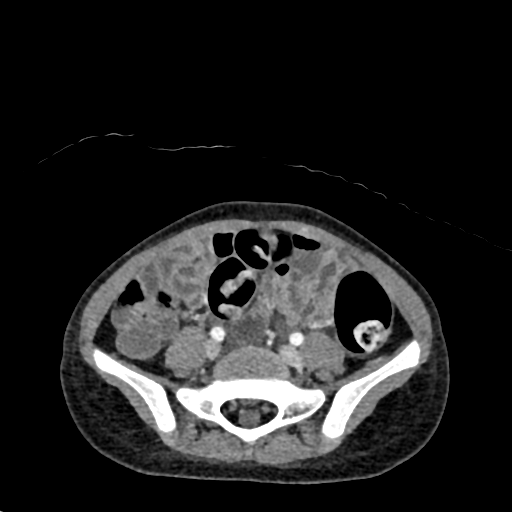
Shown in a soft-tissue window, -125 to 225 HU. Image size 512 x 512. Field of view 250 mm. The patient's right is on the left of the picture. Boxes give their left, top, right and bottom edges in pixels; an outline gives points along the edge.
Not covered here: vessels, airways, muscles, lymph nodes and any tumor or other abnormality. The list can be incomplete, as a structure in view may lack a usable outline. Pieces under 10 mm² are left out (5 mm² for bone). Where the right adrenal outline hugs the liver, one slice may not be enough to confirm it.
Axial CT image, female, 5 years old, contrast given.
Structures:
[{"structure": "small intestine", "location": ["outline (221, 230) (233, 231) (232, 252) (226, 257) (217, 259) (208, 270) (204, 284) (204, 300) (200, 307) (188, 309) (173, 292) (163, 288) (149, 295) (146, 292) (144, 283) (138, 275) (146, 262) (180, 243)", "outline (294, 232) (321, 241) (359, 264) (345, 267) (338, 274) (331, 293) (329, 320) (324, 324) (288, 324) (283, 315) (273, 309) (261, 336) (251, 341) (236, 339) (231, 328) (254, 302) (262, 275) (271, 267) (290, 262) (295, 257)"]},
{"structure": "large intestine", "location": ["outline (135, 278) (141, 282) (148, 297) (163, 290) (172, 294) (178, 302) (179, 324) (176, 332) (153, 354) (144, 358) (128, 357) (118, 350) (115, 343) (116, 330) (111, 320) (118, 293) (129, 280)", "outline (245, 227) (287, 233) (294, 253) (291, 259) (274, 263) (256, 273) (258, 286) (253, 297) (235, 321) (225, 323) (212, 316) (207, 308) (207, 280) (217, 263) (233, 255) (235, 235)", "outline (351, 267) (371, 273) (386, 290) (393, 307) (393, 320) (387, 339) (378, 349) (366, 354) (355, 354) (346, 350) (339, 343) (333, 330) (332, 308) (335, 285) (341, 273)"]},
{"structure": "bones", "location": ["outline (96, 350) (122, 366) (161, 386) (174, 419) (175, 424) (172, 429) (169, 431) (160, 429) (152, 411) (141, 394) (120, 377) (101, 369) (97, 365) (94, 358) (94, 352)", "outline (242, 379) (287, 381) (301, 390) (320, 390) (324, 399) (305, 417) (247, 441) (219, 423) (200, 417) (188, 409) (176, 394) (183, 388) (199, 391) (216, 381) with a hole (234, 397) (254, 397) (272, 401) (278, 407) (278, 413) (271, 421) (257, 428) (236, 427) (219, 411) (220, 405) (225, 400)", "outline (414, 341) (419, 348) (417, 363) (394, 372) (374, 384) (355, 405) (345, 422) (343, 431) (336, 437) (327, 436) (322, 429) (338, 391) (346, 384) (378, 370)"]},
{"structure": "skin surface", "location": ["outline (227, 201) (288, 202) (326, 212) (389, 254) (426, 290) (437, 310) (446, 343) (449, 388) (435, 431) (413, 456) (379, 475) (342, 482) (276, 484) (200, 480) (133, 471) (99, 453) (81, 435) (64, 399) (60, 362) (66, 327) (82, 294) (103, 270) (146, 237) (186, 214)"]}]